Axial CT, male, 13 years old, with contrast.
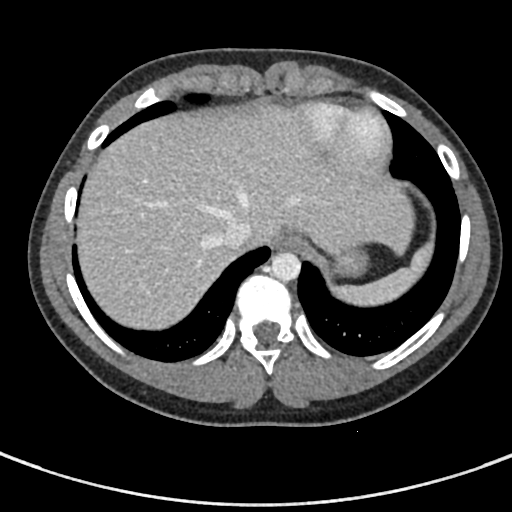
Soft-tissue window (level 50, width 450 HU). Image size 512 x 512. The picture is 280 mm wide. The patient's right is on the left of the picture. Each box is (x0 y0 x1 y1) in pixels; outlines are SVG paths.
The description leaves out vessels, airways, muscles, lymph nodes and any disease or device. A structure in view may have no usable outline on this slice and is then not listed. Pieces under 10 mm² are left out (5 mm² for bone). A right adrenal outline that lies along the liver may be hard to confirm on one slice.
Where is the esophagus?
At (273 230 301 253); 1.7 cm².
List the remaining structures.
Right lung: outline M264 247L269 251L267 258L239 282L233 304L217 336L202 351L174 361L141 355L116 340L90 309L76 272L77 267L91 299L113 323L134 332H163L185 320L232 263Z; outline M162 102L171 103L173 108L166 113L136 123L126 131L119 134L113 140L107 143L106 142L107 138L119 126L127 122L139 112Z; (193 97 203 101); 18.4 cm²
Liver: outline M267 103L285 105L289 109V122L298 135L348 178L361 183L393 180L404 188L414 213L413 230L404 253L400 255L380 242L361 243L328 253L318 248L304 232L282 228L269 242L251 247L229 262L191 309L172 325L145 329L116 321L92 295L78 256L79 204L99 155L131 129L156 118L185 111L242 108Z; 134.7 cm²
Spinal canal: (254 321 279 343)
Heart: outline M312 98L357 99L373 106L381 114L389 128L391 157L380 179L364 181L351 177L301 135L291 117L301 102Z; 17.9 cm²
Left lung: outline M387 112L407 123L437 155L457 201L459 244L451 282L431 316L391 349L370 355H353L333 347L310 324L298 296V279L303 264L309 263L317 269L326 290L335 300L353 308L371 309L396 302L407 294L428 271L436 250L438 220L432 202L410 179L397 177L391 171L394 138L386 119Z; 35.2 cm²
Stomach: (331 248 369 277); 2.7 cm²
Spleen: outline M429 240L433 242V248L425 270L399 296L375 305L360 306L344 301L332 293V287L335 285L366 284L379 280L402 267H408L415 252Z; 7.1 cm²
Bones: (64 187 76 221); outline M68 274L72 276L74 279L83 301L97 325L107 337L121 350V353L105 343L90 327L80 313L74 303L67 285L66 277Z; (88 125 108 149); (135 88 158 107); outline M229 319L233 323L234 333L233 338L228 347L217 357L205 363L195 364L194 362L196 360L212 350L217 345L224 334L226 324Z; outline M253 276H266L276 280L283 285L289 296L288 313L291 319L289 330L293 335L292 339L284 342L277 338L280 325L276 321L263 319L252 326V332L257 340L254 348L257 351L279 350L273 362L271 373L267 372L264 365L244 347L240 340L242 333L239 323L242 315L237 303L238 294L243 284Z; outline M301 315H303L309 331L314 339L329 354L328 357H323L313 352L302 341L295 326L297 319Z; outline M372 92L385 96L395 102L403 109L405 114L402 116L398 115L383 108L373 100L370 95Z; outline M438 314L443 315L439 325L435 331L422 344L389 367L380 369L374 367V364L376 362L397 349Z; outline M440 145L449 148L455 156L459 169V175L457 178L452 177L445 168L438 154V147Z; (460 216 470 260)
Skin surface: outline M228 47L329 52L362 60L390 72L412 88L453 129L487 183L501 230V273L493 300L473 336L440 373L414 393L376 413L318 427H216L161 415L117 395L97 381L58 340L34 298L28 275V236L32 218L56 161L90 109L117 80L151 60L178 52Z